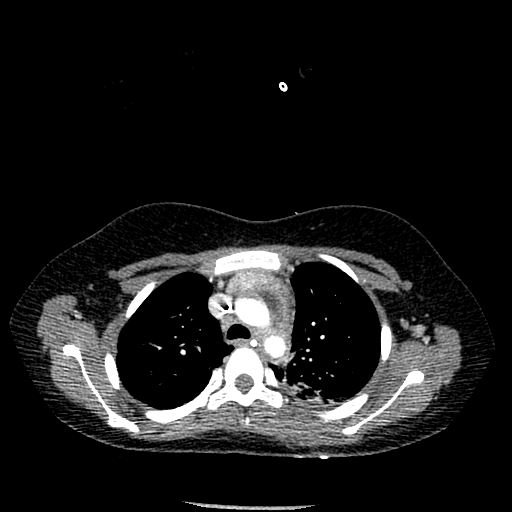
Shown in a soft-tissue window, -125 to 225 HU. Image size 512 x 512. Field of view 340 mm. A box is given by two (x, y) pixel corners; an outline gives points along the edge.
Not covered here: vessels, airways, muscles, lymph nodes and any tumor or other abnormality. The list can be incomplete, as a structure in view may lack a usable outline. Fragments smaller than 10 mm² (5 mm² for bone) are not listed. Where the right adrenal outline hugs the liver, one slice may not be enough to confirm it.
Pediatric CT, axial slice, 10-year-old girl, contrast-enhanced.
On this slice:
| Structure | Location |
|---|---|
| Right breast | outline (168, 202) (192, 204) (237, 217) (243, 222) (241, 234) (224, 244) (157, 252) (106, 269) (92, 269) (86, 265) (84, 257) (88, 246) (105, 226) (135, 208) |
| Right lung | outline (183, 273) (197, 274) (210, 284) (207, 310) (217, 321) (221, 339) (229, 350) (218, 365) (209, 369) (207, 382) (197, 394) (174, 407) (158, 408) (132, 395) (122, 382) (116, 362) (118, 341) (124, 327) (152, 292) |
| Thymus | outline (246, 270) (259, 270) (267, 272) (277, 277) (287, 287) (289, 291) (289, 296) (285, 299) (276, 290) (266, 285) (256, 285) (242, 291) (230, 291) (227, 287) (230, 279) (235, 274) |
| Vertebral canal | (235, 374)-(253, 391) |
| Esophagus | (247, 336)-(262, 349) |
| Left lung | outline (314, 262) (327, 264) (346, 274) (367, 296) (377, 316) (377, 363) (366, 382) (350, 395) (328, 397) (321, 388) (288, 376) (288, 367) (296, 365) (294, 359) (298, 353) (310, 351) (308, 347) (293, 347) (296, 293) (292, 278) (301, 264) |
| Left breast | outline (338, 205) (378, 208) (400, 218) (428, 241) (431, 248) (428, 258) (404, 259) (350, 242) (307, 236) (295, 231) (291, 226) (290, 220) (295, 214) |
| Bone | outline (67, 344) (74, 345) (79, 349) (85, 372) (103, 402) (113, 412) (122, 418) (134, 423) (137, 427) (137, 431) (135, 432) (122, 426) (112, 426) (108, 422) (108, 413) (86, 381) (82, 372) (82, 367) (79, 362) (72, 355) (66, 355) (63, 352) (63, 347); (105, 355)-(118, 388); outline (148, 284) (153, 284) (151, 291) (130, 315) (126, 315) (126, 312) (131, 302) (137, 294); outline (245, 347) (257, 355) (264, 369) (269, 369) (273, 373) (275, 384) (268, 383) (265, 375) (262, 378) (262, 383) (266, 388) (281, 396) (282, 401) (279, 407) (258, 398) (247, 405) (228, 400) (215, 409) (208, 408) (206, 402) (188, 414) (169, 422) (163, 423) (148, 417) (149, 411) (178, 408) (196, 398) (209, 383) (213, 372) (218, 369) (223, 372) (232, 354) with a hole (241, 373) (248, 374) (254, 381) (252, 388) (246, 394) (242, 394) (234, 385) (235, 378); (214, 250)-(279, 273); outline (322, 255) (331, 256) (342, 261) (349, 267) (357, 279) (354, 279) (345, 271) (324, 259); outline (361, 395) (364, 395) (366, 399) (359, 408) (352, 414) (339, 419) (325, 419) (325, 416) (329, 413) (331, 413) (344, 403); outline (416, 370) (423, 374) (422, 381) (418, 383) (408, 384) (404, 387) (388, 406) (363, 423) (354, 433) (344, 433) (343, 430) (345, 428) (359, 423) (363, 419) (367, 418) (385, 405) (400, 388) (407, 375) (410, 372); (381, 326)-(391, 359) |
| Body surface (skin) | outline (157, 202) (194, 204) (251, 220) (281, 218) (334, 205) (370, 206) (403, 218) (431, 243) (463, 281) (487, 320) (493, 345) (479, 379) (441, 430) (398, 449) (363, 457) (291, 459) (243, 453) (149, 453) (117, 449) (81, 434) (57, 416) (34, 383) (14, 339) (12, 312) (31, 281) (54, 257) (121, 214) |